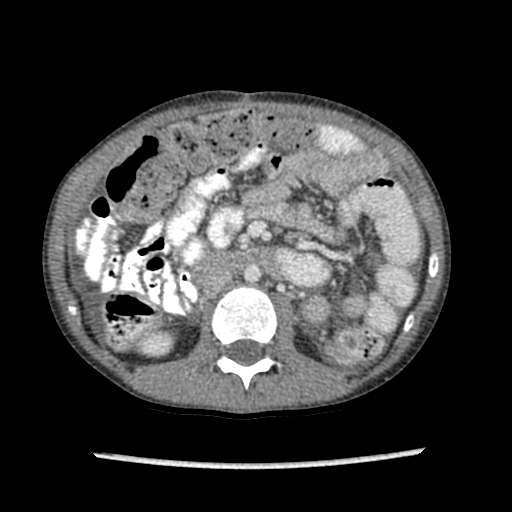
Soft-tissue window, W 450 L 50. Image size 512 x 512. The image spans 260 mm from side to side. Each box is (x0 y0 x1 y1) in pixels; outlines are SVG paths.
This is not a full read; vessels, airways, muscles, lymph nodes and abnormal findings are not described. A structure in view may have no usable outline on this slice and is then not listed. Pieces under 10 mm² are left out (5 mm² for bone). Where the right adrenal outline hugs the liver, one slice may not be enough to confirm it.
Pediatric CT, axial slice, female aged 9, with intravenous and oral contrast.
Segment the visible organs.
Spinal canal: outline M242 339L254 340L257 342L260 355L256 361L251 363H242L233 359L230 356V344L236 340Z
Duodenum: outline M269 244L275 245L272 251V257L279 275L278 279H273L267 271L257 263L244 264L235 269L233 272L226 268L211 269L204 274L201 288L192 278L191 270L193 265L200 257L206 254L221 251L246 250Z
Small intestine: outline M324 123L354 132L380 155L401 184L417 221L421 251L409 265L416 291L393 332L384 333L360 316L348 315L343 307L348 297L368 293L382 261L378 233L364 213L357 229L349 232L350 239L344 245L329 244L309 232L282 227L261 217L249 219L229 246L202 253L191 262L189 278L198 295L192 311L186 316L170 313L132 290L102 292L78 264L77 226L85 207L95 195L105 197L119 220L118 244L123 255L151 224L171 209L192 178L236 162L260 141L269 143L284 155L303 150L315 140Z; outline M282 247L314 252L326 258L331 264V276L323 291V296L330 305V315L324 323L314 326L305 320L302 314L305 295L284 277L274 257V251Z
Large intestine: outline M110 292L136 294L164 312L159 323L136 342L132 352L129 354L116 353L106 343L101 303L103 297Z; outline M235 107L304 117L318 126V132L310 143L294 152H282L260 138L232 163L217 164L196 175L188 173L177 198L151 223H133L120 217L104 193V175L144 134L179 120Z; outline M348 324L364 325L375 330L383 337L385 349L372 363L360 367H341L323 359L320 352V342L322 339L336 328Z
Right kidney: outline M161 331H167L173 336V345L171 349L167 353L159 356H147L142 354L139 350V345L142 339L149 334Z
Bones: outline M240 287L259 290L269 299L276 318L275 330L269 341L260 342L243 337L224 344L214 333L212 319L218 303L226 294Z; outline M222 357H226L242 366H251L267 357L273 363L267 370L256 372L251 377L246 387L242 379L237 374L233 372H224L221 369L217 362Z; (404 316 412 331); (429 254 437 276)
Skin surface: outline M210 90L296 92L345 104L371 116L400 136L416 153L431 177L443 204L450 237V274L443 305L414 357L395 376L369 393L335 405L261 413H226L159 405L139 399L111 382L85 361L62 333L50 307L42 269L44 227L60 182L83 155L127 121L167 100Z